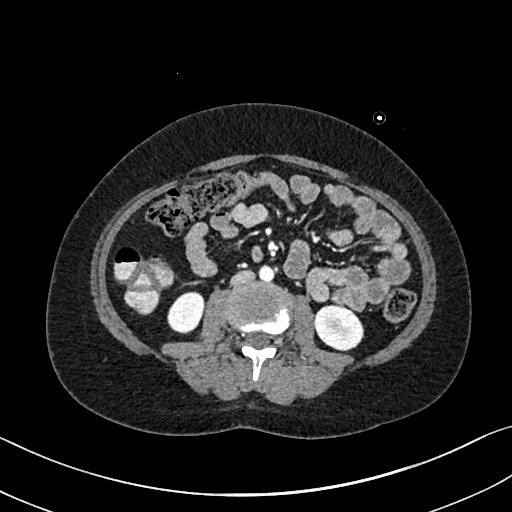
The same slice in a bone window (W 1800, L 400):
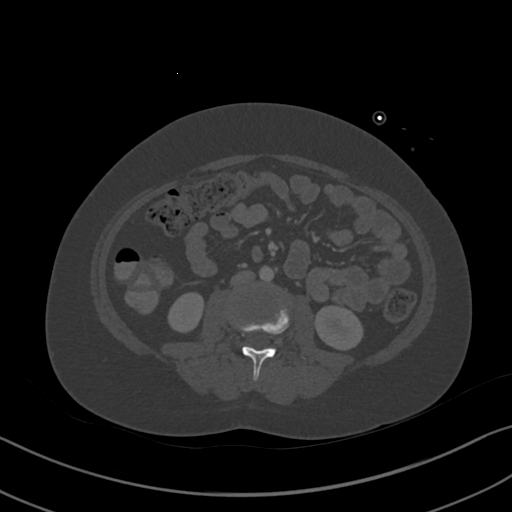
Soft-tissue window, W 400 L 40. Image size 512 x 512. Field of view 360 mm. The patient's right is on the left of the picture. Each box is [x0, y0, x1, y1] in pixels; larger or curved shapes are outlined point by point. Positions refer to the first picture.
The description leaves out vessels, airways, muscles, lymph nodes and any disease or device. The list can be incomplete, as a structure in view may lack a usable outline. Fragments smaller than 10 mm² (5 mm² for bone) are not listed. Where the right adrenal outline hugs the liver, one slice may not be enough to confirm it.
Transverse CT slice, 13 y, male, with contrast.
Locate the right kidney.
At [167, 292, 204, 332].
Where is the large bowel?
Outline 122,245 137,248 146,258 162,254 173,268 174,280 172,285 161,291 156,308 148,315 140,314 127,305 124,301 125,287 112,274 114,254; outline 239,170 247,171 251,176 251,186 247,196 234,205 222,207 201,217 179,235 168,236 160,226 144,218 147,206 163,198 166,189 211,178 221,171; [383, 287, 417, 323].
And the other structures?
Small bowel: outline 242,203 248,206 253,204 262,205 267,210 267,217 265,220 248,228 233,220 231,222 238,230 238,233 235,236 226,238 211,226 203,236 203,240 206,244 206,255 215,263 217,271 213,275 206,277 198,275 192,270 185,253 184,237 186,233 197,222 203,221 208,224 215,212 220,210 229,212; [251, 245, 262, 262]; outline 259,171 274,172 286,182 292,175 304,175 322,188 329,183 343,185 356,197 374,199 377,208 389,213 401,228 398,241 406,246 405,259 411,265 407,278 399,285 390,285 379,303 365,303 360,312 329,299 314,300 302,277 293,278 284,272 283,263 293,239 302,239 309,247 308,272 318,266 345,268 357,265 371,278 377,278 377,262 392,253 371,250 371,244 381,242 369,230 364,234 356,233 346,245 335,245 326,236 326,230 350,229 358,215 348,203 334,206 322,190 315,200 304,203 290,189 289,197 295,205 295,211 292,211 268,183 252,189 253,175
Left kidney: [315, 306, 363, 350]
Bone: outline 283,309 285,309 288,316 288,324 279,333 269,333 261,329 244,331 241,328 247,324 252,323 262,324 265,322 275,322 277,319 276,315 279,313 280,310; outline 245,345 257,350 261,350 268,347 272,347 275,349 275,353 273,356 266,358 262,362 259,369 259,374 256,379 254,379 253,377 254,363 252,359 242,352 242,347
Body surface (skin): outline 243,103 306,108 364,130 392,150 418,176 446,213 467,267 471,325 457,374 447,389 421,411 362,433 326,439 297,439 245,428 200,435 164,435 126,427 94,413 79,403 59,380 48,351 46,308 58,249 72,218 108,171 152,134 190,114